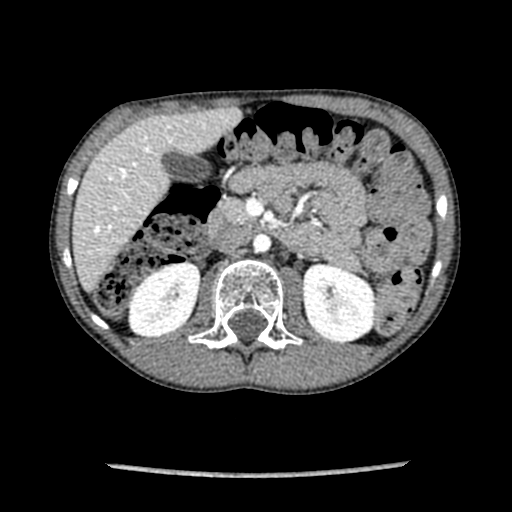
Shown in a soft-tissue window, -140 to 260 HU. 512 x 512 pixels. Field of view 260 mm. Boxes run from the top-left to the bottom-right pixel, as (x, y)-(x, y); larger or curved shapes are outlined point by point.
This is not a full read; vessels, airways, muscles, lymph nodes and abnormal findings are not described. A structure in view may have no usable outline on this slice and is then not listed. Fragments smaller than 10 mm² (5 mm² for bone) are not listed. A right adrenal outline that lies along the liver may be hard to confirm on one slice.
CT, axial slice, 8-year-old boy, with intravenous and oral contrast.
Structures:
Liver: outline (234, 106) (241, 110) (239, 119) (212, 144) (195, 150) (164, 147) (157, 152) (156, 160) (166, 182) (164, 190) (93, 286) (85, 289) (73, 252) (74, 218) (82, 182) (98, 155) (114, 138) (141, 122)
Large intestine: outline (200, 182) (214, 184) (221, 191) (219, 201) (206, 221) (212, 260) (199, 264) (181, 259) (155, 266) (137, 286) (122, 318) (113, 318) (92, 305) (92, 291) (169, 188) (179, 183); outline (271, 99) (314, 106) (383, 125) (408, 143) (425, 173) (433, 197) (431, 256) (425, 266) (425, 280) (413, 313) (397, 332) (386, 339) (376, 329) (377, 286) (363, 257) (371, 199) (360, 177) (342, 167) (319, 161) (237, 163) (221, 159) (215, 153) (217, 145) (247, 113)
Right kidney: outline (171, 265) (191, 265) (199, 271) (199, 286) (188, 315) (178, 328) (168, 333) (142, 335) (135, 332) (130, 326) (130, 320) (131, 306) (136, 295) (150, 275)
Gallbladder: outline (167, 149) (182, 150) (206, 162) (209, 165) (208, 177) (202, 180) (172, 179) (159, 159) (160, 154)
Duodenum: outline (222, 201) (225, 203) (232, 220) (230, 222) (222, 221) (218, 226) (217, 236) (212, 237) (210, 234) (209, 222)
Pancreas: (226, 198)-(246, 222)
Small intestine: outline (298, 163) (318, 163) (337, 168) (353, 175) (363, 185) (366, 216) (360, 231) (362, 240) (357, 246) (363, 266) (361, 273) (338, 267) (325, 259) (300, 255) (286, 248) (276, 237) (276, 232) (292, 224) (325, 225) (314, 202) (320, 187) (300, 187) (287, 212) (271, 208) (254, 191) (240, 193) (228, 187) (228, 180) (240, 170)
Spinal canal: outline (246, 310) (258, 312) (264, 318) (265, 322) (263, 328) (256, 335) (250, 338) (240, 337) (234, 331) (230, 324) (230, 319) (233, 315) (238, 312)
Left kidney: outline (317, 265) (346, 272) (370, 287) (373, 295) (372, 320) (369, 327) (359, 335) (348, 340) (336, 339) (320, 332) (310, 322) (306, 308) (305, 276)
Skeleton: (63, 248)-(71, 266); (67, 178)-(77, 193); (93, 316)-(107, 327); outline (243, 260) (264, 263) (276, 273) (282, 291) (283, 326) (287, 332) (301, 339) (301, 343) (287, 343) (282, 348) (275, 349) (260, 341) (259, 335) (268, 325) (268, 320) (258, 309) (249, 306) (236, 310) (227, 320) (227, 325) (236, 336) (234, 342) (211, 348) (204, 343) (189, 341) (189, 336) (214, 326) (214, 289) (219, 274) (228, 266); (432, 262)-(441, 276); (436, 196)-(447, 216)
Outer skin contour: outline (318, 88) (361, 92) (396, 104) (416, 117) (441, 148) (457, 191) (460, 247) (455, 278) (437, 317) (412, 345) (376, 372) (345, 387) (321, 393) (291, 395) (252, 389) (182, 391) (154, 383) (132, 371) (98, 344) (75, 320) (62, 298) (52, 270) (49, 252) (51, 210) (58, 179) (71, 152) (101, 116) (125, 102) (195, 91) (278, 92)